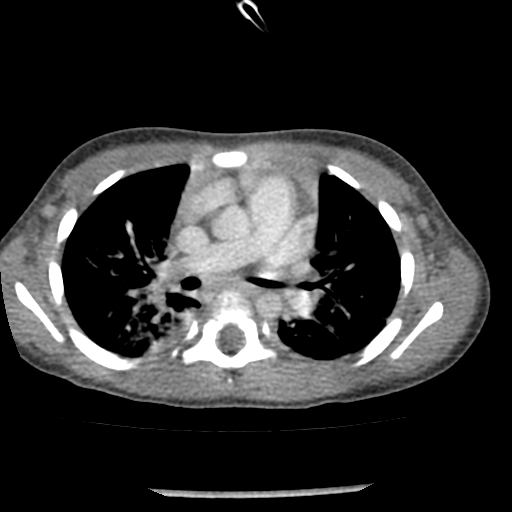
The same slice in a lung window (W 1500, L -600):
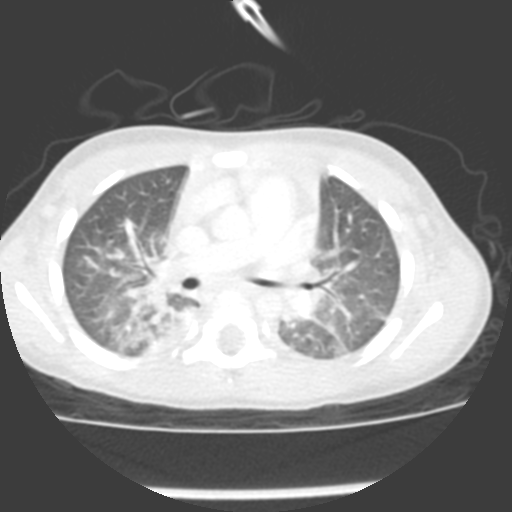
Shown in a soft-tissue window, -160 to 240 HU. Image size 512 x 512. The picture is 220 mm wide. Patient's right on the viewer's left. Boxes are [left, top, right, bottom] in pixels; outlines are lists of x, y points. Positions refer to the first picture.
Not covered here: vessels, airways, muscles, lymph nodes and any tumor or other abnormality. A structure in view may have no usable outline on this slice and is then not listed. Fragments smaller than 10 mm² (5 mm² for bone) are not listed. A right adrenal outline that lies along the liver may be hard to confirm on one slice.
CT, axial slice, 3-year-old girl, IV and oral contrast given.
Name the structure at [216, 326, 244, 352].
Spinal canal.
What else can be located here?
- Right lung: outline 177,164 185,165 188,172 167,233 162,238 161,254 149,256 141,253 132,223 127,220 124,224 137,262 152,274 144,286 130,288 124,293 136,301 130,317 135,325 128,323 125,326 129,333 128,341 134,347 142,346 141,352 125,355 112,351 84,331 70,308 62,275 66,243 81,215 111,186 140,172; [168, 294, 192, 310]
- Left lung: outline 326,176 334,176 358,192 384,220 399,258 399,289 385,323 365,345 350,351 340,342 335,356 317,359 286,344 279,329 281,322 291,328 298,321 317,322 318,312 327,303 337,305 331,284 324,280 326,276 314,265 319,253 316,246 319,186 321,178
- Heart: outline 245,169 284,173 309,196 317,216 307,259 298,269 284,274 272,274 255,267 215,273 181,269 174,260 173,233 183,203 205,182
- Bones: outline 18,282 27,290 61,335 61,341 58,341 52,335 44,323 27,306 21,302 16,293 15,288 15,285; [49, 262, 62, 303]; [57, 209, 76, 241]; outline 71,329 79,332 100,348 115,355 122,360 132,363 132,366 126,369 114,369 97,363 89,358 76,346 70,335; [94, 170, 123, 193]; [172, 349, 177, 356]; outline 225,293 237,294 237,305 246,309 248,311 247,316 255,323 259,343 274,355 250,361 240,367 221,367 209,360 200,359 186,362 184,352 199,342 203,335 204,325 214,319 223,306 223,295 with a hole 230,322 235,323 244,332 246,338 245,345 231,357 223,354 218,349 215,341 218,331; [187, 321, 197, 338]; [213, 151, 246, 166]; [263, 325, 267, 333]; [328, 166, 359, 187]; outline 397,318 401,321 400,327 391,341 374,357 364,363 358,364 358,362 364,356 363,354 369,344 392,320; [379, 201, 401, 230]; outline 436,302 439,302 442,305 441,316 437,320 426,326 409,343 398,357 393,358 391,354 413,331 429,309; [401, 252, 414, 293]
- Skin surface: outline 150,126 212,132 331,129 366,136 391,148 420,174 477,252 485,268 489,305 477,336 456,362 422,383 369,399 302,409 191,409 140,402 82,387 38,369 21,353 1,305 4,300 0,276 1,233 17,219 53,170 76,148 109,132